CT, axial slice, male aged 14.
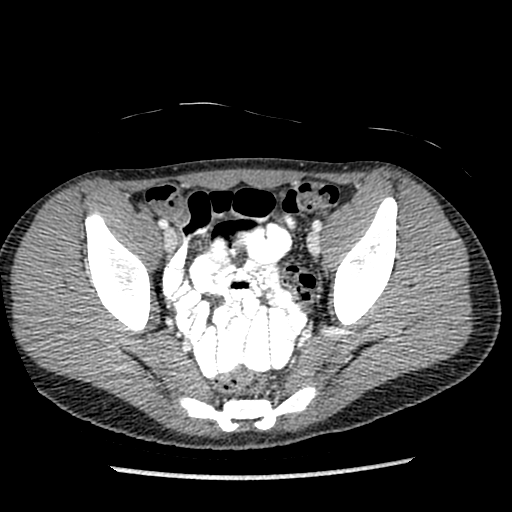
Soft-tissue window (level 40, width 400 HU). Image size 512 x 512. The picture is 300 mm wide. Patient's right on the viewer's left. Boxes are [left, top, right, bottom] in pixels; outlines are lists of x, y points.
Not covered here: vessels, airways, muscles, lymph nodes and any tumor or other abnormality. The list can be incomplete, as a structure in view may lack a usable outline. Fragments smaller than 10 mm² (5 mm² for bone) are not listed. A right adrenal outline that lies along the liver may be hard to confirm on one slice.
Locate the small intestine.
Outline 160,183 172,183 184,194 197,189 208,191 245,186 269,189 276,194 277,210 288,222 292,239 291,248 279,263 277,282 292,303 307,316 282,369 261,371 241,361 213,376 206,376 200,369 186,332 176,326 174,306 163,296 163,273 180,244 181,236 169,219 144,202 144,190.
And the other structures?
- Rectum: outline 237,364 240,364 253,372 266,376 269,379 267,388 260,394 231,394 218,389 213,382 215,378 229,372
- Large intestine: outline 302,180 322,181 338,186 341,191 341,197 338,204 331,209 316,212 299,214 283,213 280,207 284,192 296,182; outline 288,258 303,263 314,270 317,274 318,282 314,294 313,307 310,310 300,307 295,302 290,291 282,282 281,268 283,263
- Skeleton: outline 96,213 103,219 112,235 136,256 146,269 150,286 150,309 148,319 140,330 135,331 119,321 101,302 91,281 91,274 88,272 90,270 87,267 85,221; outline 307,387 314,388 315,394 304,409 277,415 273,425 267,429 260,429 255,425 256,422 263,419 262,416 259,416 253,418 231,418 230,421 238,426 231,431 225,431 214,419 192,417 180,402 183,398 193,398 221,412 224,409 224,404 231,400 267,400 270,403 271,409 274,410 296,392; outline 388,197 397,207 397,256 393,259 389,278 378,298 358,320 344,323 338,318 333,305 337,269 365,234 381,203
- Outer skin contour: outline 258,157 320,162 388,162 412,172 438,191 476,234 497,281 500,325 495,342 482,363 465,379 441,393 366,425 281,447 247,451 200,451 133,439 82,421 43,395 22,359 1,298 1,240 25,211 63,182 94,170 152,168 197,160